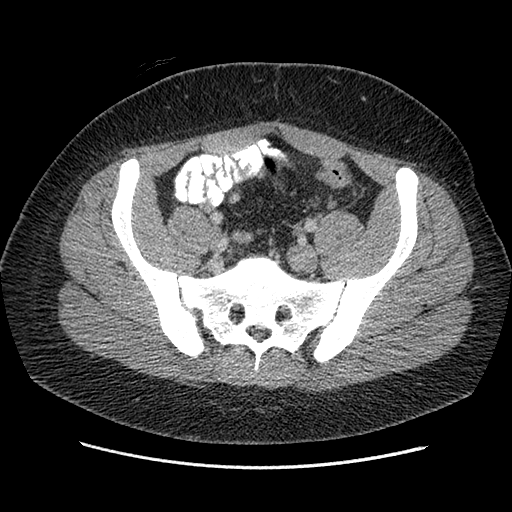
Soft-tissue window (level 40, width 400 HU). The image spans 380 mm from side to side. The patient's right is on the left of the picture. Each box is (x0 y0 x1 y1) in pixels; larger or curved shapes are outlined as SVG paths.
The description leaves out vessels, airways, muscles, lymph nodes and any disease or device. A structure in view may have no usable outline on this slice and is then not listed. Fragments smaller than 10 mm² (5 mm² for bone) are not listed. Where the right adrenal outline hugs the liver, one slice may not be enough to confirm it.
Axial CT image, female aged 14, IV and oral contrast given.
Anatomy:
Small intestine: outline M259 141L270 142L283 154L268 155L261 163L262 175L221 203L213 206L195 205L181 201L175 196L174 175L189 159L202 155L230 154Z; 22.5 cm². Large intestine at outline M270 157L274 158L279 163L280 166L279 180L275 184L272 183L267 177L263 165L264 160Z; outline M323 159L335 160L344 164L350 172V179L347 182L338 186H327L321 183L317 176V169L318 165Z; 6.2 cm². Bones: outline M130 159H135L139 165L131 206L134 241L148 263L162 271H172L177 278L181 275L211 278L249 258L269 259L297 280L320 284L341 280L344 288L349 279L371 276L389 261L399 240L401 213L395 175L401 168L410 169L418 181L415 243L398 270L374 296L352 340L325 361L314 356L326 327L318 325L292 352L273 345L267 348L262 352L256 370L255 352L246 344H223L216 339L204 325L203 311L197 306L191 308L190 313L203 348L196 356L189 355L180 351L162 330L153 296L113 227L111 211L120 169Z with a hole M179 286L182 289V302L178 294Z with a hole M234 302L242 303L245 308V319L237 325L227 316Z with a hole M282 303L291 309L292 317L278 323L274 316Z with a hole M251 324L270 328L271 336L258 343L245 332Z. Skin surface at outline M230 62L328 64L372 74L421 102L459 139L471 162L479 195L511 262L510 292L497 338L479 379L465 397L436 411L363 435L311 443L238 445L186 441L133 429L73 405L33 379L12 332L2 297L0 272L1 249L28 196L71 139L115 103L171 74Z.